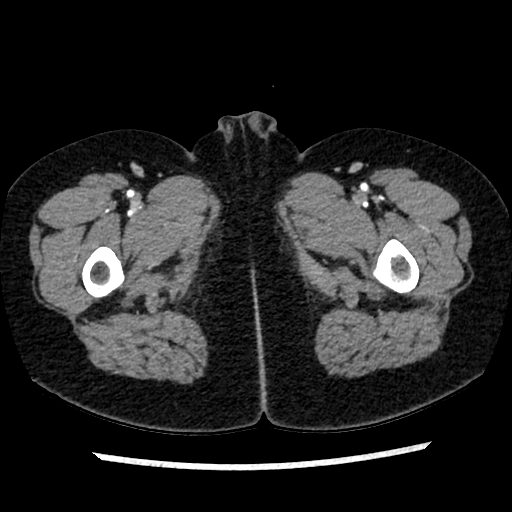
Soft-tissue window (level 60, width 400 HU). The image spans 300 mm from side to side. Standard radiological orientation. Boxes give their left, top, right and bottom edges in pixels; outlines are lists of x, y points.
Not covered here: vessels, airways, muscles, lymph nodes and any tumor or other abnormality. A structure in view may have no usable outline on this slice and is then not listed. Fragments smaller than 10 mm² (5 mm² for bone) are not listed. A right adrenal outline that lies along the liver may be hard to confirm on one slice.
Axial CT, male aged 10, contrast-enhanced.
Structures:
| Structure | Location |
|---|---|
| Upper right femur | left=81, top=246, right=124, bottom=297 |
| Gonad | left=247, top=112, right=263, bottom=134 |
| Upper left femur | left=372, top=239, right=419, bottom=292 |
| Body surface (skin) | outline (249, 112) (269, 116) (290, 139) (302, 146) (345, 130) (366, 127) (414, 136) (456, 153) (490, 181) (510, 214) (510, 298) (489, 358) (468, 386) (430, 407) (364, 429) (306, 433) (261, 422) (230, 433) (178, 435) (145, 431) (96, 417) (65, 403) (35, 381) (19, 351) (1, 297) (1, 214) (16, 180) (45, 155) (95, 134) (137, 129) (190, 144) (224, 118) |